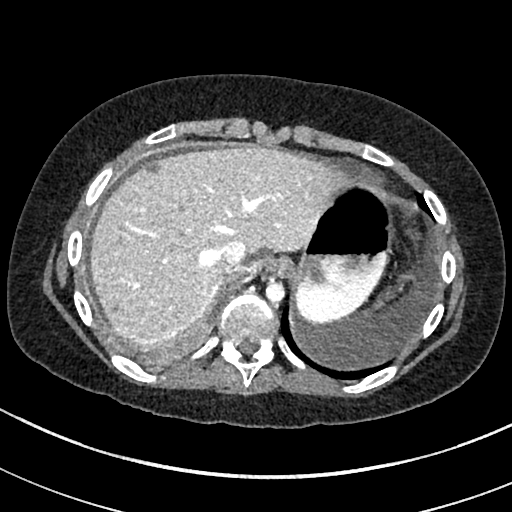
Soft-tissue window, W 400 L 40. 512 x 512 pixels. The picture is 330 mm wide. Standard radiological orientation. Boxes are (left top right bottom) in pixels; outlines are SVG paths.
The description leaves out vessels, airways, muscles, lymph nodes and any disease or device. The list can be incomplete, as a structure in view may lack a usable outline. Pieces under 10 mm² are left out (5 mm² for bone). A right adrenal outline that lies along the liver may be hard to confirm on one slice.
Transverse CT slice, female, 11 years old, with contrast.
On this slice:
[{"structure": "spinal canal", "location": ["(239 336 258 356)"]},
{"structure": "left lung", "location": ["outline M284 313H286L289 332L295 345L309 361H306L296 354L286 341L282 333L281 327L282 317Z", "outline M322 369L337 372L373 370L362 377L354 379H343L329 375Z", "(419 199 426 209)"]},
{"structure": "esophagus", "location": ["(277 263 288 277)"]},
{"structure": "liver", "location": ["outline M244 148L288 152L337 170L356 181L339 187L326 200L314 217L303 245L296 251L246 254V244L240 240L229 241L219 250L202 249L197 255L202 266L211 267L223 261L231 266L209 308L193 325L167 343L156 347L132 343L106 315L94 285L91 247L104 205L125 180L156 160L204 150Z"]},
{"structure": "stomach", "location": ["outline M357 183L376 190L390 208L392 243L389 258L377 286L360 306L331 323H308L300 318L295 308L306 241L314 220L328 200L341 188Z"]},
{"structure": "bones", "location": ["(68 232 81 264)", "(74 293 91 324)", "outline M105 170L111 171L107 183L98 197L92 203H87L86 195L91 184Z", "outline M114 356H121L134 362L144 372L153 376L154 379L152 381H141L129 376L114 365L112 362V358Z", "outline M171 126L173 127L174 132V135L172 137L154 143H149L147 141V139L154 133Z", "(194 338 217 357)", "outline M245 294H252L263 301L270 310L271 316L266 318L259 315L258 309L253 304H243L239 308L233 309L223 319L222 314L224 309L230 302L235 298Z", "outline M262 340H268L270 342L273 355L269 361L258 369L251 378L249 383L245 385L242 373L223 356L222 350L224 343L228 341L232 342L233 346L240 354L238 360L243 364H250L256 361L254 355L260 348Z", "outline M280 341H282L285 347L302 362L303 365L301 367L295 365L288 358L284 349L279 343Z", "outline M390 367H393L395 369V372L392 377L377 386L359 392L347 391L345 389L348 386L358 384L366 377L376 372Z", "outline M367 147H371L378 150L387 156L391 160V164L384 165L364 157L363 153Z", "outline M426 191H429L434 194L442 205L445 212V221L443 223H441L435 218L429 207L424 197Z", "outline M438 305H441L443 308L441 317L434 329L428 335H425L424 324L432 310Z", "(442 252 455 282)"]},
{"structure": "skin surface", "location": ["outline M203 74L280 76L368 92L422 117L469 159L481 176L497 212L505 254V292L501 318L491 347L466 381L443 397L420 407L359 423L294 429L203 425L152 415L84 391L48 371L20 348L12 335L7 315L8 264L18 220L52 150L79 120L107 100L153 82Z"]}]